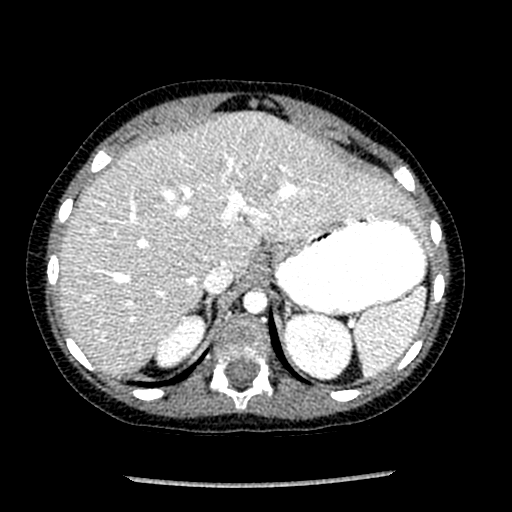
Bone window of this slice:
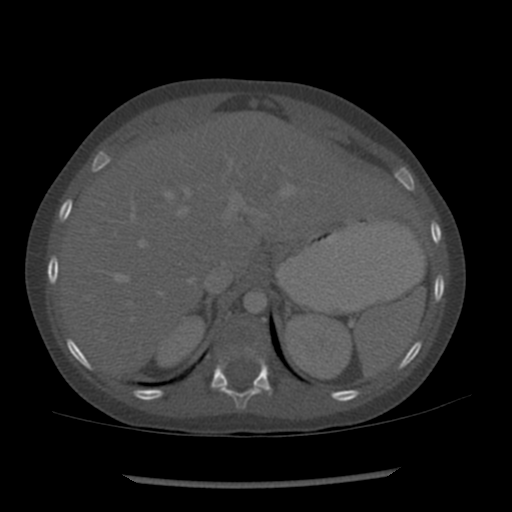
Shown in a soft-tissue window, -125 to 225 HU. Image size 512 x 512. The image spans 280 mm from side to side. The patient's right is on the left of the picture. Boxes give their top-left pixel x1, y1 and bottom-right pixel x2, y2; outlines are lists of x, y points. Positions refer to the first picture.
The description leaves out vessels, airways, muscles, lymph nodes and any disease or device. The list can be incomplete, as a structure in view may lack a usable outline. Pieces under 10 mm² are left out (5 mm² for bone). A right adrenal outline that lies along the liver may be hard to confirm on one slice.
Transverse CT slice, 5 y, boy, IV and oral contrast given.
Outlined structures:
- Liver: outline [241, 111, 271, 115, 314, 139, 376, 189, 389, 202, 391, 212, 351, 215, 284, 241, 263, 239, 250, 253, 244, 266, 232, 269, 214, 265, 202, 280, 203, 288, 197, 301, 162, 336, 147, 362, 131, 373, 108, 373, 81, 345, 68, 323, 63, 306, 60, 248, 76, 207, 99, 175, 144, 142]; about 134.1 cm² on this slice
- Right kidney: x1=156 y1=315 x2=205 y2=368; about 5.1 cm² on this slice
- Right adrenal gland: outline [208, 293, 211, 294, 213, 298, 210, 304, 210, 321, 207, 325, 206, 310, 204, 305, 202, 305, 194, 312, 192, 312, 196, 306, 206, 298]
- Spinal canal: x1=225 y1=359 x2=258 y2=385
- Left lung: x1=271 y1=329 x2=280 y2=354
- Stomach: outline [374, 215, 397, 218, 419, 237, 427, 268, 414, 288, 391, 301, 341, 314, 302, 307, 281, 289, 274, 277, 274, 267, 292, 245, 328, 226]; about 33.9 cm² on this slice
- Left adrenal gland: x1=283 y1=298 x2=297 y2=318
- Left kidney: outline [300, 313, 327, 316, 340, 322, 349, 331, 352, 343, 351, 356, 346, 367, 337, 376, 330, 379, 314, 377, 300, 369, 290, 356, 285, 342, 284, 329, 288, 320]; about 10.7 cm² on this slice
- Spleen: outline [422, 286, 426, 289, 425, 301, 421, 320, 413, 338, 392, 363, 376, 373, 364, 375, 354, 337, 354, 325, 357, 319, 362, 313, 393, 303]; about 11.5 cm² on this slice
- Skeleton: x1=47 y1=256 x2=58 y2=283; x1=59 y1=199 x2=72 y2=221; x1=67 y1=339 x2=92 y2=369; x1=92 y1=151 x2=110 y2=171; x1=134 y1=389 x2=162 y2=400; outline [259, 358, 263, 360, 263, 363, 267, 367, 267, 380, 271, 388, 271, 393, 262, 389, 259, 393, 252, 395, 247, 400, 245, 407, 241, 408, 236, 407, 236, 404, 230, 395, 220, 391, 218, 388, 213, 388, 210, 386, 213, 379, 214, 370, 218, 365, 225, 363, 222, 371, 228, 382, 226, 387, 238, 393, 243, 393, 251, 389, 254, 386, 253, 381, 257, 377, 261, 369, 261, 364, 258, 359]; x1=331 y1=390 x2=358 y2=401; x1=394 y1=167 x2=414 y2=190; x1=398 y1=341 x2=421 y2=368; x1=430 y1=221 x2=441 y2=243; x1=433 y1=274 x2=444 y2=301
- Outer skin contour: outline [201, 79, 295, 83, 329, 92, 350, 102, 380, 122, 408, 148, 445, 202, 457, 228, 463, 253, 464, 290, 459, 315, 447, 344, 427, 376, 405, 399, 381, 415, 359, 423, 308, 432, 198, 435, 140, 427, 119, 421, 89, 403, 68, 383, 52, 359, 34, 318, 26, 287, 28, 240, 46, 193, 83, 141, 114, 110, 154, 88]